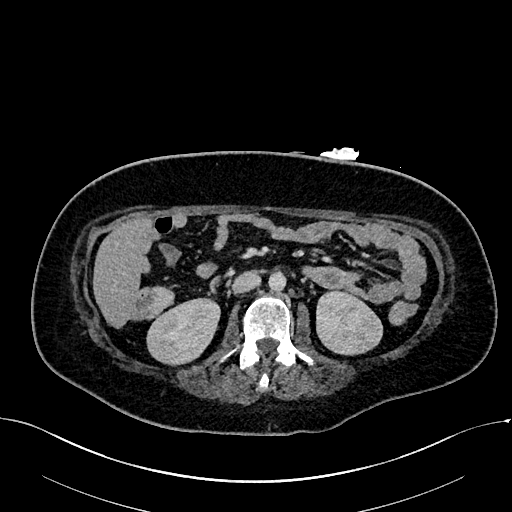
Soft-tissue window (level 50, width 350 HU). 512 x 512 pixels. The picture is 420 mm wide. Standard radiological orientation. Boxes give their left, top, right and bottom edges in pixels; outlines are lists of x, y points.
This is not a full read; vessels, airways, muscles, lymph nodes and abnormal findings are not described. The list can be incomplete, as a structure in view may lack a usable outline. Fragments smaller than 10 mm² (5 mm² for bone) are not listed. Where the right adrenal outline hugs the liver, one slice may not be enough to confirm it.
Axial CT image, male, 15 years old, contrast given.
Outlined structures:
[{"structure": "spinal canal", "location": ["left=256, top=338, right=279, bottom=353"]},
{"structure": "liver", "location": ["outline (136, 219) (150, 219) (151, 227) (143, 249) (139, 281) (129, 313) (123, 324) (114, 328) (101, 312) (94, 295) (95, 260) (107, 236) (118, 226)"], "area": "about 28.0 cm² on this slice"},
{"structure": "duodenum", "location": ["left=251, top=265, right=280, bottom=273"]},
{"structure": "small intestine", "location": ["outline (178, 213) (183, 213) (186, 216) (187, 220) (185, 224) (182, 227) (174, 225) (168, 233) (163, 233) (161, 235) (161, 239) (154, 241) (151, 244) (150, 248) (146, 253) (147, 258) (151, 264) (151, 270) (148, 273) (143, 273) (142, 270) (144, 252) (153, 227) (154, 219) (157, 216) (170, 216)", "outline (161, 242) (171, 244) (181, 252) (181, 254) (175, 262) (174, 268) (168, 267) (165, 264) (166, 258) (158, 247)", "left=196, top=261, right=218, bottom=279", "outline (238, 213) (259, 214) (277, 227) (285, 226) (294, 231) (319, 221) (361, 226) (374, 222) (400, 236) (405, 234) (419, 244) (418, 251) (425, 257) (426, 280) (420, 285) (421, 294) (414, 300) (397, 295) (387, 302) (375, 303) (344, 289) (328, 289) (308, 278) (300, 270) (301, 266) (335, 266) (346, 272) (356, 272) (360, 277) (353, 284) (366, 293) (378, 284) (403, 282) (400, 276) (404, 268) (395, 249) (379, 249) (371, 242) (367, 246) (360, 246) (340, 229) (334, 230) (329, 238) (312, 243) (274, 239) (269, 231) (251, 223) (230, 220) (227, 222) (227, 240) (216, 251) (213, 247) (217, 235) (216, 217)"], "area": "about 52.1 cm² on this slice"},
{"structure": "large intestine", "location": ["left=129, top=286, right=174, bottom=321", "left=388, top=299, right=418, bottom=325"], "area": "about 11.9 cm² on this slice"},
{"structure": "right kidney", "location": ["outline (196, 298) (213, 300) (220, 308) (219, 320) (210, 342) (198, 357) (188, 363) (178, 366) (161, 363) (150, 354) (147, 348) (146, 337) (150, 326) (164, 312)"], "area": "about 24.6 cm² on this slice"},
{"structure": "left kidney", "location": ["outline (332, 290) (346, 292) (357, 297) (379, 317) (382, 324) (382, 336) (371, 350) (358, 355) (343, 355) (330, 350) (319, 339) (315, 325) (318, 301) (321, 295)"], "area": "about 23.2 cm² on this slice"},
{"structure": "skeleton", "location": ["outline (261, 298) (278, 299) (285, 305) (290, 318) (290, 341) (299, 352) (311, 359) (310, 363) (301, 358) (296, 352) (294, 354) (295, 360) (290, 365) (287, 366) (278, 361) (276, 359) (279, 355) (277, 348) (280, 342) (278, 339) (266, 335) (255, 341) (258, 359) (249, 366) (243, 368) (240, 366) (240, 354) (245, 341) (244, 318) (249, 307)", "left=260, top=374, right=268, bottom=386"]},
{"structure": "outer skin contour", "location": ["outline (217, 150) (302, 150) (312, 157) (395, 170) (428, 184) (446, 196) (471, 223) (485, 253) (495, 287) (497, 323) (491, 346) (483, 360) (470, 373) (442, 387) (392, 399) (324, 431) (289, 435) (218, 435) (164, 429) (113, 409) (57, 375) (44, 362) (36, 347) (30, 302) (38, 261) (60, 211) (87, 184) (121, 166) (158, 156)"]}]